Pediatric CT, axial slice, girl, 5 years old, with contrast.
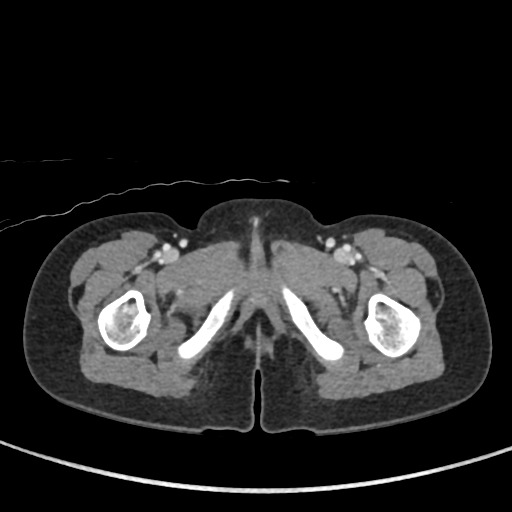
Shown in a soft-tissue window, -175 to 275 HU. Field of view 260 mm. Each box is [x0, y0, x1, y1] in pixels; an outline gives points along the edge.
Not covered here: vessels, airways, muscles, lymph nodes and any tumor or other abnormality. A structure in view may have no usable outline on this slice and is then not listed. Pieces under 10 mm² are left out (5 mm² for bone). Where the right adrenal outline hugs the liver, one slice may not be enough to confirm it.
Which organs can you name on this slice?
Right proximal femur and left proximal femur.
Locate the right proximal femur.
At [98, 290, 149, 350].
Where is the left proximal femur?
At [365, 294, 419, 356].
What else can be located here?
Other bones: outline 230,291 232,293 232,297 230,300 229,308 220,326 207,343 197,353 189,358 182,357 178,351 179,347 190,339 199,330 207,319 213,307; outline 284,288 287,288 302,302 316,327 326,337 341,346 343,351 339,358 335,360 325,359 315,350 309,340 292,319 290,310 284,297
Skin surface: outline 236,198 289,200 331,222 366,214 395,216 423,224 443,236 471,268 487,310 491,358 479,388 463,403 427,417 376,429 328,435 262,430 167,431 97,416 65,405 47,394 26,362 23,328 32,283 57,243 75,228 104,216 156,212 190,223 212,206